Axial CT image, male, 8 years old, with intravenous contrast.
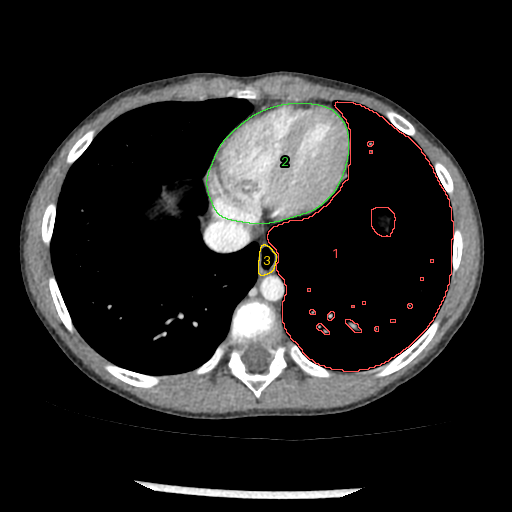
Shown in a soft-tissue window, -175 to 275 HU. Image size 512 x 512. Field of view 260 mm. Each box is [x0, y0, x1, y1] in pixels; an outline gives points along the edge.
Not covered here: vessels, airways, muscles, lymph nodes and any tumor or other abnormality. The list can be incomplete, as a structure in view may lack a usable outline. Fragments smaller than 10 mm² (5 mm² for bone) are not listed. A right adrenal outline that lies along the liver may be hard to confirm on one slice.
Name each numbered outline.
1: left lung
2: heart
3: esophagus
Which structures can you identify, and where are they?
- Right lung: outline 221,98 246,100 252,109 217,144 201,176 161,182 139,215 146,224 170,227 181,224 187,217 194,218 203,245 216,254 232,254 255,243 258,247 257,276 236,303 225,336 206,361 180,373 155,375 127,369 107,359 80,334 62,296 52,265 50,245 64,181 72,165 96,136 123,114 159,102 205,102 with a hole 179,310 184,313 184,318 165,326 163,323 with a hole 164,329 168,334 153,343 151,339; [188, 184, 206, 213]
- Liver: [163, 194, 175, 213]
- Heart: outline 288,103 325,106 344,122 348,134 348,155 336,189 315,209 279,221 249,223 222,217 214,209 206,186 208,171 220,144 252,115
- Spinal canal: outline 254,343 262,344 266,346 270,351 270,360 263,367 250,367 242,359 243,350 250,344
- Esophagus: outline 263,244 269,246 276,254 276,261 274,268 271,272 264,275 260,275 258,273 258,260 260,247
- Left lung: outline 337,101 353,102 376,112 421,149 449,199 453,221 449,284 433,320 400,353 380,365 358,371 319,365 290,338 282,322 286,286 276,270 278,254 267,239 273,226 307,218 325,206 348,178 350,130 334,105 with a hole 376,207 387,207 394,214 394,227 389,236 378,234 371,225 371,210 with a hole 346,319 356,323 361,331 355,332 345,322
- Bones: [42, 206, 55, 241]; outline 51,280 55,282 69,315 70,327 67,327 58,315 50,292; [68, 133, 91, 161]; outline 110,366 150,376 154,378 156,382 149,387 138,387 131,385 113,375 108,370 108,367; [200, 350, 221, 372]; outline 278,349 281,349 283,351 285,365 258,395 256,395 245,383 233,373 229,365 232,354 237,353 244,366 245,371 248,374 266,375 270,370 270,365 274,357 274,352; outline 251,302 258,302 263,304 270,310 273,318 271,326 267,331 259,333 253,337 244,337 239,339 235,337 232,333 234,318 238,310 242,306; [239, 90, 253, 97]; outline 294,347 297,348 309,361 322,368 327,373 327,375 324,377 320,377 313,375 303,369 291,354 291,351; outline 433,324 435,324 437,327 435,333 426,346 411,361 401,368 386,375 383,375 381,373 384,368 416,342; [389, 113, 413, 134]; [436, 164, 453, 191]; [452, 233, 462, 267]
- Skin surface: outline 271,72 310,74 372,92 407,112 446,148 469,184 481,221 483,266 475,299 459,328 432,361 390,392 351,410 323,415 196,419 138,405 85,374 61,349 36,313 26,291 20,264 20,231 26,205 42,170 61,143 84,119 116,95 142,84 186,74 249,76